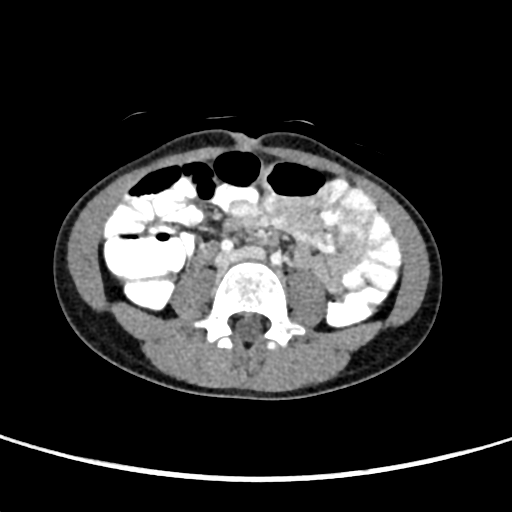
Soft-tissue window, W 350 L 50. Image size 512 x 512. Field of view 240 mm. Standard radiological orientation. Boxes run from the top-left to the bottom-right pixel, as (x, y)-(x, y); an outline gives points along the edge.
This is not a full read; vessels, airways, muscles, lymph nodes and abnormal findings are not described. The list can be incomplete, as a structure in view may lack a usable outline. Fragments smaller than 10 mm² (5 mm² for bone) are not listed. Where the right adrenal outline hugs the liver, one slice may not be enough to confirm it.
Axial CT, female, 4 years old, with contrast.
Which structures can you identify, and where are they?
| Organ or tissue | Where |
|---|---|
| Small bowel | outline (195, 159) (209, 162) (218, 181) (242, 188) (245, 201) (251, 205) (259, 203) (267, 193) (281, 199) (311, 199) (322, 192) (329, 180) (337, 178) (358, 188) (380, 210) (401, 252) (401, 265) (393, 287) (388, 291) (367, 282) (359, 288) (329, 294) (311, 270) (293, 262) (293, 239) (286, 233) (268, 228) (252, 231) (240, 247) (231, 238) (224, 237) (214, 260) (202, 268) (192, 266) (177, 229) (168, 223) (153, 222) (141, 231) (119, 231) (105, 239) (102, 237) (112, 209) (137, 179) (160, 166) |
| Large bowel | outline (158, 224) (168, 225) (176, 231) (186, 259) (175, 279) (168, 302) (161, 310) (156, 311) (138, 305) (126, 297) (120, 280) (106, 266) (104, 244) (115, 234) (141, 233); outline (237, 149) (253, 151) (264, 165) (276, 160) (302, 164) (319, 172) (325, 178) (325, 184) (316, 195) (311, 197) (280, 197) (267, 191) (259, 201) (250, 203) (246, 199) (246, 190) (242, 186) (226, 183) (214, 172) (214, 158) (220, 153); outline (367, 285) (371, 285) (386, 293) (385, 299) (373, 313) (366, 318) (349, 325) (333, 326) (326, 322) (327, 300) (331, 296) (358, 290) |
| Bone | outline (246, 262) (262, 264) (278, 277) (285, 294) (287, 318) (292, 324) (300, 326) (304, 330) (303, 333) (292, 334) (282, 345) (266, 337) (271, 327) (271, 321) (266, 315) (242, 310) (231, 314) (227, 319) (230, 347) (220, 347) (217, 339) (208, 339) (208, 331) (196, 324) (209, 317) (216, 291) (228, 271) |
| Body surface (skin) | outline (208, 128) (224, 128) (245, 134) (275, 131) (304, 134) (364, 166) (407, 199) (427, 225) (441, 263) (439, 307) (427, 335) (413, 352) (386, 371) (348, 387) (296, 399) (261, 400) (211, 397) (171, 389) (121, 369) (82, 341) (62, 311) (54, 284) (54, 249) (64, 219) (93, 185) (114, 170) (174, 138) |